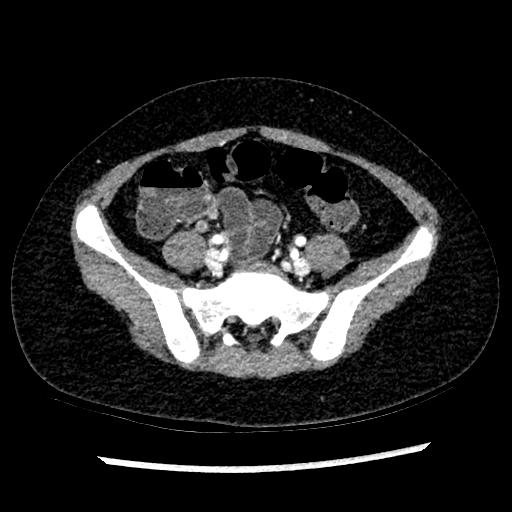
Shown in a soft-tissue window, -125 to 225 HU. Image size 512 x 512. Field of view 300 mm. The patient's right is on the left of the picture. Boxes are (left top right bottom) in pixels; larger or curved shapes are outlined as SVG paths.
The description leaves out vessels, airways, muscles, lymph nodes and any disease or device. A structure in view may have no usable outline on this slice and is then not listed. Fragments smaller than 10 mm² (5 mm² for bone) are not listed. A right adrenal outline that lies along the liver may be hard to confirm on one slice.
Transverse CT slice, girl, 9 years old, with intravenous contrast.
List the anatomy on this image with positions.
[{"structure": "small intestine", "location": ["outline M227 186L239 188L249 200L259 198L269 200L282 213L279 228L265 254L244 264L234 263L230 259L224 217L217 206L218 194Z"]},
{"structure": "large intestine", "location": ["outline M161 158L168 159L178 170L186 164L194 166L215 197V204L201 217L189 222H178L167 235L154 240L138 232L135 215L142 170L149 161Z", "outline M250 139L265 143L273 161L285 148L300 146L322 154L327 166L335 164L342 167L349 179L348 191L360 211L350 229L343 232L322 223L307 204L305 195L285 185L272 169L256 180L216 183L206 167V149L218 145L228 150L235 143Z"]},
{"structure": "skeleton", "location": ["outline M89 205L96 209L115 250L134 271L149 282L176 291L182 313L195 336L199 350L198 355L190 362L178 359L169 348L152 299L139 282L119 262L79 238L76 220L78 214Z", "outline M242 272L278 276L301 292H324L328 296L327 303L307 326L287 334L278 345L271 342L279 331L281 321L273 315L259 323L249 324L237 314H230L223 319L218 330L213 333L205 331L194 311L184 303L182 292L186 288L212 289Z", "(223 334 235 345)", "outline M423 227L432 238L429 253L424 257L401 265L379 281L356 306L340 353L331 359H317L312 354L311 349L336 296L345 290L362 286L384 273L401 257L418 231Z"]},
{"structure": "outer skin contour", "location": ["outline M241 76L300 80L356 100L411 140L467 200L493 253L499 299L495 322L485 346L456 379L411 401L359 417L313 425L258 428L169 421L109 409L58 391L30 365L14 326L10 283L20 239L51 182L89 143L146 102L190 84Z"]}]